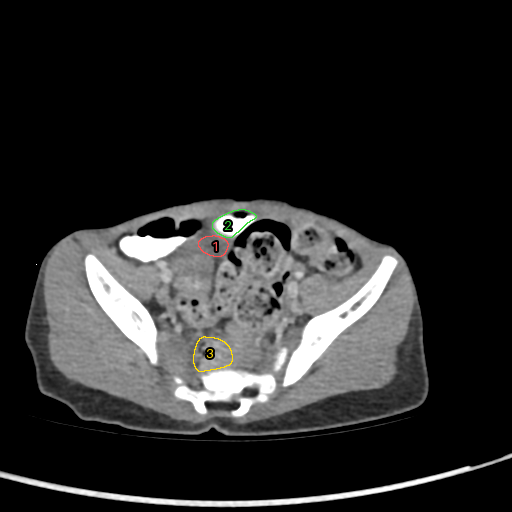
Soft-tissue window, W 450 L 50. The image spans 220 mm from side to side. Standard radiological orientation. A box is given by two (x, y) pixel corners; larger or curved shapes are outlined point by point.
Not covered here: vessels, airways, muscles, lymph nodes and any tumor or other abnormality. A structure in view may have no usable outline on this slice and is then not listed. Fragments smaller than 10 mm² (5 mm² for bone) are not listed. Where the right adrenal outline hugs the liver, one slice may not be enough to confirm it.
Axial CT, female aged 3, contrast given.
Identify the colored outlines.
1: urinary bladder
2: small intestine
3: rectum
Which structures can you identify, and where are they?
Large intestine: outline (163, 215) (198, 218) (203, 222) (203, 231) (196, 238) (182, 242) (171, 253) (148, 262) (130, 257) (120, 249) (118, 244) (124, 236) (144, 222); outline (262, 217) (282, 220) (292, 228) (303, 223) (319, 225) (343, 237) (353, 249) (356, 261) (350, 272) (338, 276) (309, 265) (305, 255) (293, 251) (292, 272) (284, 290) (283, 309) (274, 324) (253, 339) (260, 353) (259, 361) (252, 366) (241, 366) (234, 363) (233, 350) (225, 336) (225, 325) (231, 318) (223, 316) (207, 327) (189, 325) (176, 306) (177, 292) (173, 284) (180, 275) (203, 274) (210, 282) (210, 299) (214, 294) (218, 267) (233, 240) (248, 224)
Gonad (ovary): (175, 251)-(213, 272)
Rectum: (193, 336)-(232, 371)
Urinary bladder: (198, 235)-(228, 256)
Small intestine: (212, 209)-(256, 237)
Bones: outline (88, 255) (93, 255) (148, 312) (156, 329) (155, 349) (157, 358) (155, 363) (151, 362) (147, 354) (116, 325) (98, 303) (90, 288) (86, 274) (85, 259); outline (221, 370) (231, 370) (257, 376) (268, 374) (273, 377) (275, 386) (273, 390) (266, 395) (266, 400) (255, 400) (248, 410) (240, 416) (233, 415) (232, 412) (240, 407) (241, 398) (251, 400) (257, 398) (260, 394) (260, 386) (257, 383) (244, 386) (239, 392) (233, 393) (227, 399) (205, 400) (203, 403) (206, 410) (205, 413) (197, 411) (191, 401) (176, 396) (175, 391) (179, 386) (185, 386) (193, 392) (207, 391) (202, 377) (211, 372); (275, 348)-(286, 369); outline (385, 256) (391, 256) (397, 262) (373, 305) (340, 332) (299, 379) (284, 385) (290, 358) (300, 345) (308, 322) (314, 317) (336, 308) (357, 293) (375, 273)
Skin surface: outline (212, 198) (276, 200) (292, 204) (328, 216) (396, 251) (412, 276) (421, 311) (427, 367) (427, 390) (421, 402) (408, 411) (376, 421) (245, 439) (218, 434) (149, 433) (96, 423) (78, 416) (46, 394) (35, 374) (26, 340) (26, 321) (36, 279) (49, 251) (66, 236) (81, 230) (156, 217)